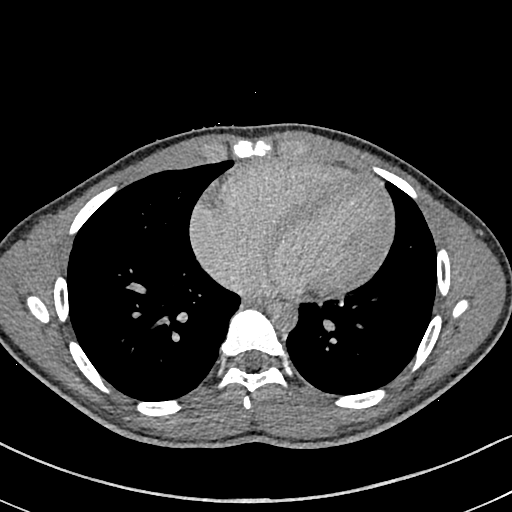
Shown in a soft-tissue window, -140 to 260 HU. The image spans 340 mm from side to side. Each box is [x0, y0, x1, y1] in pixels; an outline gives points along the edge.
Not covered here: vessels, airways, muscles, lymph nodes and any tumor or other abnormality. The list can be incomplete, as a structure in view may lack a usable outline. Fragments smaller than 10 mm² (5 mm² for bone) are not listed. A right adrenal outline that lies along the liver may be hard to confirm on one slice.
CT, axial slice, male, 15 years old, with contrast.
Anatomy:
Right lung: outline 226,161 230,166 214,178 197,198 187,228 189,244 199,267 231,293 231,315 225,336 205,376 186,393 159,401 132,397 117,389 98,371 76,336 68,302 68,263 74,239 85,222 109,198 134,182 167,170 186,170 with a hole 131,281 142,284 147,292 139,294 127,290 125,286 with a hole 133,311 140,311 142,314 138,318 133,318 131,316 with a hole 180,311 188,313 188,320 183,324 174,320 with a hole 163,315 168,315 171,323 151,329 with a hole 172,330 180,335 178,342 171,340; area 119.2 cm²
Heart: outline 273,159 304,160 354,170 371,176 383,186 393,209 393,233 381,263 366,281 330,297 283,299 233,291 202,267 190,238 192,214 201,195 224,173 244,164; area 103.8 cm²
Vertebral canal: outline 247,351 254,351 263,356 263,365 260,370 251,372 242,367 241,357
Esophagus: outline 246,296 264,298 266,300 265,310 260,311 254,307 245,306 244,299; area 1.2 cm²
Left lung: outline 389,183 415,203 433,241 435,293 431,314 417,348 392,379 360,393 324,391 298,370 290,358 286,341 298,324 302,305 312,305 320,310 325,304 330,304 343,311 344,301 367,285 384,263 396,234 396,209 387,187 with a hole 324,317 329,317 336,324 334,332 329,334 323,329 321,320 with a hole 358,321 365,327 362,330 353,326 with a hole 333,334 338,342 327,352 324,348; area 66.2 cm²
Bone: outline 31,296 35,296 38,298 45,306 48,312 48,320 46,322 41,321 32,313 27,303 28,298; outline 58,278 62,278 65,281 67,290 68,309 67,315 65,319 62,321 57,314 54,303 53,290; outline 112,187 115,187 113,193 85,220 76,231 70,233 70,227 72,222 79,211 94,196; outline 71,342 74,342 80,347 97,372 103,385 108,390 106,392 93,384 78,367 70,352; outline 163,401 175,401 180,408 173,413 161,416 150,416 142,413 137,408 138,405 142,402; outline 231,367 237,368 240,371 245,372 247,374 259,374 274,367 282,375 285,385 276,382 270,382 257,387 253,391 250,391 244,385 237,382 232,382 220,386 224,376; outline 245,310 255,310 269,321 275,332 275,336 282,347 284,355 272,355 253,348 246,349 235,355 227,355 224,353 221,347 228,337 232,319 239,312; outline 241,140 250,142 252,149 260,140 266,145 268,145 270,148 261,156 252,154 247,157 240,157 235,153 233,147; [243, 396, 250, 408]; outline 375,390 382,390 384,395 377,403 369,407 349,408 339,406 336,404 336,402 344,396 362,394; outline 375,167 388,171 407,182 414,190 416,196 411,196 395,184 381,176 374,170; outline 436,316 439,316 441,319 441,325 438,336 426,358 417,368 413,370 420,343 430,322; outline 441,250 444,250 446,252 450,266 450,284 447,292 444,295 438,286 437,277 437,257 438,253; [453, 300, 467, 317]
Body surface (skin): outline 283,123 309,124 345,132 397,156 469,209 490,230 510,259 510,323 482,359 447,390 399,423 365,439 336,447 285,449 267,443 242,443 210,449 180,449 141,443 114,433 49,388 1,347 0,240 23,219 123,156 161,138 210,126